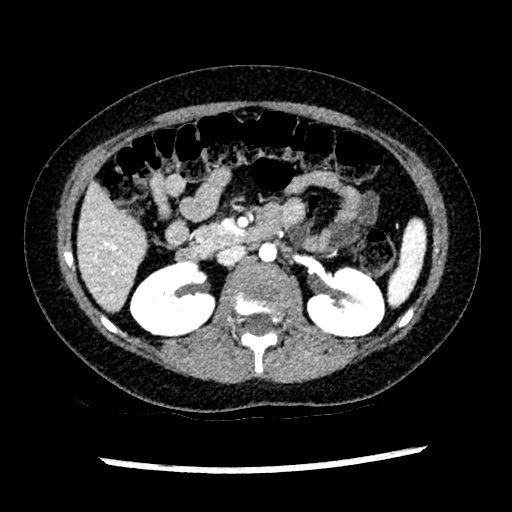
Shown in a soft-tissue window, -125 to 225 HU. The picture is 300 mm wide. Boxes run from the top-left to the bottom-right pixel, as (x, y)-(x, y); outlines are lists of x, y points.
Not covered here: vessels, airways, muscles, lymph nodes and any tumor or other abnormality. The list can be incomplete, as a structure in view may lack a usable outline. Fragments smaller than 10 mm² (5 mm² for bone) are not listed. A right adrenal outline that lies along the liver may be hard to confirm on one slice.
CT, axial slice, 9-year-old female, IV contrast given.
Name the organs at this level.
Spinal canal, liver, spleen, pancreas, duodenum, small intestine, large intestine, right kidney and left kidney.
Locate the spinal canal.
At (247, 313)-(271, 334).
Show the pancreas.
Outline (211, 222) (217, 222) (221, 224) (227, 229) (236, 232) (238, 236) (234, 244) (228, 245) (218, 250) (212, 256) (207, 258) (205, 256) (205, 251) (201, 247) (191, 245) (190, 242) (196, 230) (199, 227).
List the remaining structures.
- Liver: outline (94, 180) (105, 196) (135, 221) (146, 236) (145, 251) (131, 287) (122, 306) (115, 312) (106, 310) (97, 302) (78, 264) (78, 223) (87, 189)
- Spleen: outline (415, 217) (421, 219) (425, 227) (425, 253) (419, 274) (411, 291) (398, 306) (393, 307) (388, 302) (389, 279) (399, 262) (406, 226) (408, 222)
- Duodenum: (174, 247)-(203, 261); (237, 216)-(279, 243)
- Small intestine: outline (222, 167) (228, 167) (232, 175) (223, 188) (214, 211) (203, 220) (188, 221) (186, 223) (189, 228) (187, 239) (177, 246) (169, 245) (164, 237) (164, 230) (172, 220) (160, 221) (158, 219) (157, 209) (151, 196) (151, 184) (155, 173) (159, 171) (164, 176) (174, 174) (185, 182) (180, 194) (166, 196) (171, 209) (181, 216) (182, 214) (178, 209) (180, 199) (185, 196) (192, 197) (210, 174) (215, 169); outline (262, 158) (284, 162) (296, 174) (331, 172) (342, 183) (360, 192) (374, 190) (378, 194) (375, 222) (363, 225) (358, 239) (333, 251) (312, 253) (294, 246) (287, 229) (275, 215) (259, 215) (265, 203) (281, 205) (285, 198) (283, 193) (266, 192) (254, 183) (249, 169)
- Large intestine: outline (274, 109) (288, 112) (301, 120) (322, 123) (333, 130) (351, 130) (365, 136) (380, 149) (383, 156) (381, 164) (371, 178) (363, 181) (342, 178) (335, 172) (331, 161) (321, 169) (310, 169) (297, 161) (274, 156) (262, 156) (239, 165) (212, 166) (205, 178) (195, 182) (173, 171) (157, 169) (137, 200) (138, 219) (127, 215) (103, 189) (102, 172) (113, 167) (117, 149) (133, 138) (162, 128) (177, 127) (223, 110) (242, 119); (358, 227)-(395, 277)
- Right kidney: outline (180, 263) (194, 263) (198, 268) (191, 281) (179, 287) (174, 295) (181, 298) (188, 294) (209, 294) (214, 299) (213, 310) (201, 325) (187, 333) (160, 335) (148, 331) (132, 315) (130, 303) (133, 295) (138, 286) (151, 274) (169, 265)
- Left kidney: outline (345, 267) (358, 270) (371, 278) (383, 296) (383, 315) (378, 324) (364, 335) (346, 337) (325, 331) (316, 325) (306, 308) (308, 300) (316, 294) (326, 294) (333, 301) (344, 300) (350, 296) (338, 288) (334, 276) (337, 270)
- Skeleton: (64, 252)-(72, 265); (101, 317)-(117, 331); outline (239, 296) (245, 301) (255, 302) (259, 306) (260, 305) (264, 308) (267, 308) (269, 311) (254, 311) (248, 314) (239, 313) (236, 309) (237, 298); outline (245, 333) (249, 333) (258, 337) (268, 333) (274, 333) (277, 337) (276, 342) (266, 347) (263, 351) (261, 358) (262, 370) (260, 372) (257, 372) (255, 370) (255, 357) (253, 350) (248, 345) (245, 345) (241, 342) (241, 337); (399, 310)-(412, 326)
- Outer skin contour: outline (234, 64) (304, 68) (343, 78) (375, 92) (430, 132) (452, 157) (469, 186) (479, 218) (481, 251) (477, 278) (466, 308) (447, 337) (417, 367) (373, 397) (333, 407) (267, 406) (216, 414) (190, 413) (152, 405) (105, 379) (77, 355) (53, 329) (34, 295) (24, 256) (24, 221) (32, 188) (55, 150) (90, 118) (144, 86) (184, 72)